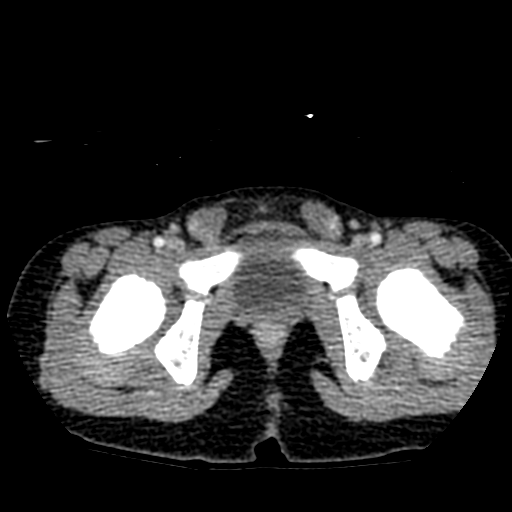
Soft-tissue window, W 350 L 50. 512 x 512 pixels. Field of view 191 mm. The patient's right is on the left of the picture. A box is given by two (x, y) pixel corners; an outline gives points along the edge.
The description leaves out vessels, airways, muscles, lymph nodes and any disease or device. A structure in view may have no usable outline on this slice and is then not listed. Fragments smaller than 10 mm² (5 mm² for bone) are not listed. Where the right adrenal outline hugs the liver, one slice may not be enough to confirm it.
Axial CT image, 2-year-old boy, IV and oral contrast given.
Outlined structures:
[{"structure": "right proximal femur", "location": ["outline (126, 274) (137, 274) (155, 284) (163, 296) (166, 312) (161, 325) (150, 336) (121, 355) (109, 357) (96, 347) (90, 335) (90, 323) (108, 290) (117, 279)"]},
{"structure": "gonads (testes)", "location": ["(196, 206)-(226, 233)", "(301, 202)-(333, 228)"]},
{"structure": "urinary bladder", "location": ["outline (262, 254) (282, 254) (290, 257) (305, 281) (305, 295) (298, 302) (290, 305) (257, 311) (240, 311) (233, 302) (233, 283) (236, 271) (246, 258)"]},
{"structure": "left proximal femur", "location": ["outline (408, 267) (421, 271) (464, 317) (453, 343) (440, 358) (428, 356) (418, 346) (392, 331) (378, 313) (378, 285) (390, 272)"]},
{"structure": "other bones", "location": ["outline (190, 299) (202, 302) (203, 310) (197, 345) (196, 374) (187, 386) (183, 383) (178, 383) (173, 378) (157, 358) (154, 350) (167, 331) (180, 318) (186, 302)", "outline (226, 251) (234, 252) (239, 255) (237, 263) (230, 274) (222, 281) (213, 284) (208, 289) (206, 294) (189, 288) (185, 280) (180, 276) (179, 270) (183, 264) (189, 261) (203, 260)", "outline (302, 248) (316, 249) (332, 256) (351, 258) (354, 260) (358, 266) (351, 283) (346, 287) (334, 291) (327, 281) (319, 280) (309, 275) (301, 263) (294, 257) (295, 253)", "outline (348, 295) (352, 295) (355, 298) (359, 311) (379, 331) (385, 342) (385, 348) (381, 352) (372, 374) (366, 380) (354, 380) (346, 370) (343, 335) (336, 301) (338, 298)"]},
{"structure": "skin surface", "location": ["outline (264, 185) (309, 188) (375, 212) (461, 220) (485, 230) (510, 248) (507, 299) (510, 308) (477, 383) (456, 414) (430, 441) (410, 451) (363, 461) (326, 464) (299, 463) (271, 451) (227, 465) (167, 460) (103, 447) (75, 434) (60, 420) (34, 383) (10, 324) (12, 292) (30, 258) (48, 241) (74, 228) (152, 216) (200, 196)"]}]